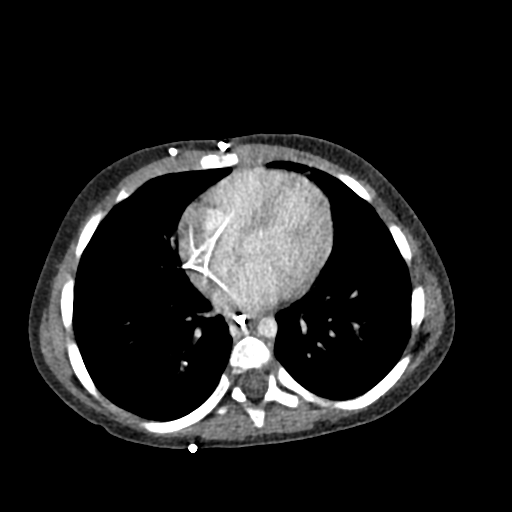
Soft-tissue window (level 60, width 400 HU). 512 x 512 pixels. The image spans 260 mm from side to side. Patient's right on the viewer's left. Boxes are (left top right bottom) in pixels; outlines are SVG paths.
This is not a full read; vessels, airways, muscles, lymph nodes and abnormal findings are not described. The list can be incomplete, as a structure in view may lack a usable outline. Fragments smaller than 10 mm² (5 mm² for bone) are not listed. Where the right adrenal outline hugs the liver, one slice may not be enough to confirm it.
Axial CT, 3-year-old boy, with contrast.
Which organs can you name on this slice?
Right lung, heart, esophagus, spinal canal and left lung.
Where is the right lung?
Outline M216 168H227L229 172L186 206L170 243L189 281L209 304L203 315H219L225 321L231 337L229 357L216 386L200 405L175 419H148L108 399L97 388L86 368L72 321L78 265L102 220L115 205L145 182L164 174Z.
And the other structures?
- Heart: outline M256 167L287 170L307 178L324 194L331 218L330 249L313 282L298 298L264 315L240 307L219 309L214 305L190 280L178 243L180 220L196 197L232 171Z
- Esophagus: outline M234 308L241 309L255 315L256 321L251 331H242L226 316L225 312L227 310Z
- Spinal canal: outline M253 368L260 370L267 379V389L264 395L261 397L247 396L240 386L244 373Z
- Left lung: outline M314 170L332 176L374 210L389 232L409 277V336L401 354L374 385L345 399H332L306 388L291 375L274 352L278 334L277 315L316 288L334 246L332 201L328 192L311 177Z with a hole M300 313L304 314L308 324L305 336L301 335L297 320Z with a hole M351 321L362 325L358 337L351 330Z; (278 162 303 171)
- Bones: outline M70 280L72 281V311L70 323L67 327L62 319L61 296L64 285Z; outline M69 344H74L76 346L85 369L93 384L95 394L90 392L76 375L70 361L68 351Z; outline M98 214H101V216L91 236L79 255H77L76 247L83 229L90 219Z; outline M223 375L227 378L229 383L227 388L217 403L197 421L188 426L171 432L151 431L144 425L149 423L170 422L188 415L200 407L214 393L220 384Z; outline M211 154L224 156L228 154H235L237 157V161L230 165H224L220 167H202L200 163L202 158L204 156Z; outline M248 336L256 338L261 341L267 348L269 352V357L265 362L258 367H248L244 369L238 365H232L230 361L237 343Z; (232 387 245 401); (248 409 263 426); outline M271 375L273 376L275 380V385L279 390L286 394L295 396L297 398V404L295 406L286 405L275 399H265V395L268 390L269 377Z; outline M280 368H282L295 382L319 401L307 400L296 391L284 385L278 377V372Z; outline M404 358H407L408 362L401 375L385 392L372 402L363 407L355 409H345L337 407L335 405L339 402L355 400L363 396L377 385Z; (339 175 369 199); (390 226 411 259); outline M420 287L423 291L424 296V314L418 324H412V294L416 289Z
- Skin surface: outline M260 133L307 135L337 144L367 161L399 192L433 242L449 280L455 318L447 353L431 376L396 408L377 419L340 431L281 443L204 449L157 447L118 437L68 406L46 383L32 357L28 332L30 306L56 232L87 183L124 156L169 142Z